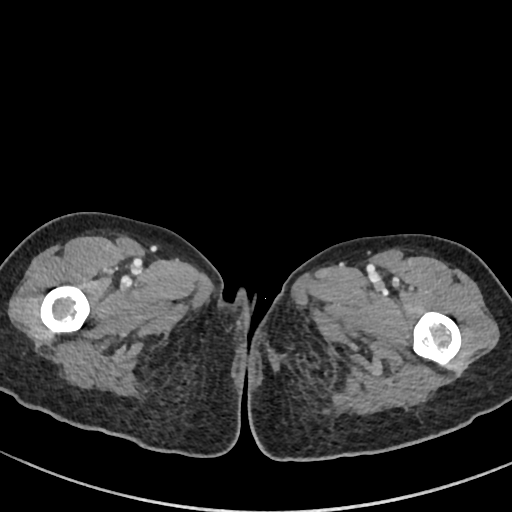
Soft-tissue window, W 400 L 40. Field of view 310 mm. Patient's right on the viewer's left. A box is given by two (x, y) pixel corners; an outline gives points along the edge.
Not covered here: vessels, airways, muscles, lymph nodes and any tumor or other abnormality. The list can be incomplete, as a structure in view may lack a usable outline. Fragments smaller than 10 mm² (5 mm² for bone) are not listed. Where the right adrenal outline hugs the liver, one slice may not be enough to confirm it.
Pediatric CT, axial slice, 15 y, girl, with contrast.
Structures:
| Organ or tissue | Where |
|---|---|
| Left proximal femur | outline (426, 313) (437, 313) (445, 316) (455, 324) (459, 331) (460, 344) (458, 350) (451, 358) (442, 363) (424, 357) (414, 351) (414, 327) (420, 318) |
| Other bones | outline (62, 286) (72, 286) (80, 290) (88, 302) (89, 312) (78, 329) (54, 332) (42, 321) (40, 308) (44, 298) (52, 290) |
| Outer skin contour | outline (77, 212) (114, 214) (175, 233) (212, 265) (228, 292) (246, 296) (258, 312) (271, 303) (298, 267) (341, 242) (369, 236) (425, 234) (461, 244) (478, 256) (510, 291) (510, 403) (452, 433) (429, 441) (378, 455) (322, 461) (274, 459) (246, 434) (224, 453) (211, 457) (161, 453) (111, 435) (75, 427) (26, 407) (0, 390) (0, 263) (45, 223) |